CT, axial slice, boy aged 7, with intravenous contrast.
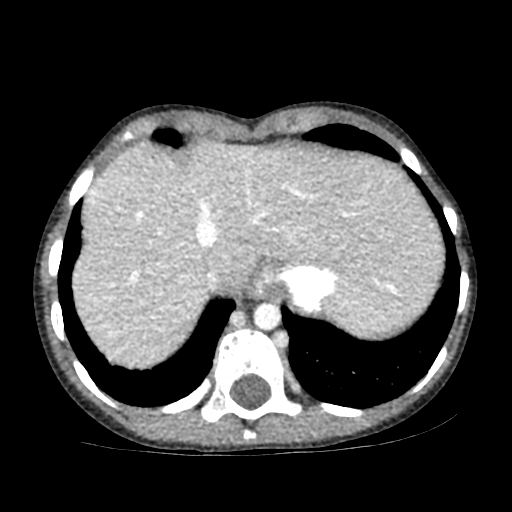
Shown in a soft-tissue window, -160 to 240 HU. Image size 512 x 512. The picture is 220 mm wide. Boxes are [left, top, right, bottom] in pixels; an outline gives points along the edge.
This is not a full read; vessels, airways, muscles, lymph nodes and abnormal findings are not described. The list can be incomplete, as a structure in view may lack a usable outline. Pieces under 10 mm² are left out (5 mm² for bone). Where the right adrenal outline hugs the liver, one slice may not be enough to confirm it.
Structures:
Spinal canal: [233, 376, 268, 407]
Right lung: outline 76,208 81,228 79,252 69,274 71,301 85,335 109,366 131,372 153,370 171,360 190,341 212,303 222,300 233,303 215,343 211,366 199,384 186,395 160,405 126,403 107,393 78,358 64,327 58,287 64,240; [155, 130, 179, 145]
Left lung: outline 417,181 441,210 453,239 459,266 457,305 447,335 427,370 396,397 369,407 323,401 302,386 292,369 290,336 282,319 283,309 300,318 324,322 361,342 393,340 416,325 443,286 448,251 440,221; outline 330,124 344,124 347,126 352,126 375,136 394,150 396,159 390,159 364,149 345,148 317,139 309,139 307,137 307,134 311,131
Esophagus: [246, 258, 275, 300]
Liver: outline 187,135 241,146 296,139 343,151 363,152 401,167 427,203 443,239 443,273 425,310 407,326 368,303 336,294 344,276 332,265 309,259 278,264 274,258 264,256 249,272 239,297 215,294 207,301 188,337 170,355 145,368 129,368 112,362 86,330 74,296 73,273 84,246 81,223 84,201 98,173 127,148 156,142 179,149 187,144
Spleen: [325, 297, 402, 338]
Stomach: outline 295,262 312,262 329,266 341,276 339,285 326,300 323,312 319,317 308,317 295,311 290,304 290,297 287,292 275,282 277,269 280,266
Bones: [48, 241, 61, 274]; [51, 303, 63, 337]; [70, 171, 92, 202]; outline 76,363 80,364 83,367 97,389 110,402 106,402 101,399 82,382 75,369; [164, 382, 209, 413]; outline 238,330 260,332 275,348 283,369 283,392 288,401 299,406 296,414 272,411 248,419 228,412 214,421 203,417 202,410 210,400 216,385 215,372 222,340 with a hole 244,373 261,376 272,391 270,398 254,410 241,407 229,395 233,381; [324, 404, 359, 416]; [402, 150, 419, 171]; outline 443,350 445,352 445,357 437,370 421,386 418,387 428,375 439,353; [444, 208, 455, 229]; [460, 274, 468, 308]
Skin surface: outline 304,102 356,106 389,120 417,147 455,204 471,255 473,304 465,340 454,367 436,393 399,423 360,439 310,451 177,452 141,445 115,434 88,414 61,384 46,355 35,315 34,271 38,250 48,221 68,182 99,140 115,124 139,110 160,105 192,105 254,116